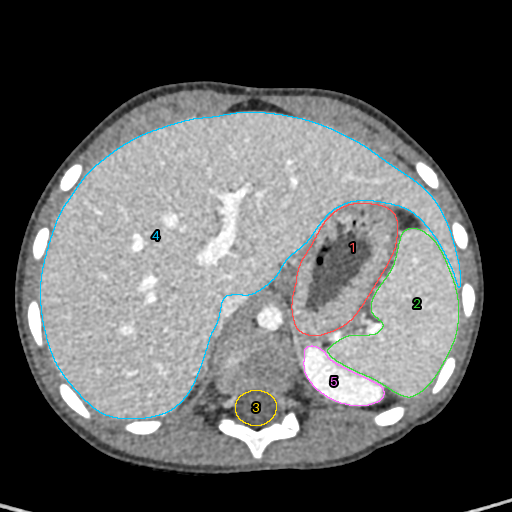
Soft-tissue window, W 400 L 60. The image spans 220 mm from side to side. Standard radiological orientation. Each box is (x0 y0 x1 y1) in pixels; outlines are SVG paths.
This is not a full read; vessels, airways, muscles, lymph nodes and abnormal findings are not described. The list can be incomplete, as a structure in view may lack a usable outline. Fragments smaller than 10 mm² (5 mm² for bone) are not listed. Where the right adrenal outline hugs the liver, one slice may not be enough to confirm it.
Axial CT, boy aged 6, with contrast.
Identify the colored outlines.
1: stomach
2: spleen
3: spinal canal
4: liver
5: left kidney
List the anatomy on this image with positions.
Spinal canal: (235 390 276 425)
Liver: outline M236 112L282 114L321 124L364 145L420 184L439 206L451 232L459 263L460 286H457L437 240L412 212L398 205L372 200L345 203L325 217L307 242L285 261L267 285L252 294H232L223 299L195 381L179 404L165 413L145 418L105 415L85 401L67 381L56 365L46 339L40 281L56 220L84 176L123 144L184 120Z
Spleen: outline M408 228L420 229L436 242L453 278L458 299V323L451 348L432 381L410 397L400 395L343 365L327 352L333 343L345 336L374 334L382 327L371 312V301L394 263L402 232Z
Stomach: outline M353 203L382 205L395 214V248L351 320L321 335L302 333L294 324L291 309L298 267L324 221L337 209Z
Right adrenal gland: outline M217 329L219 330V332L210 352L207 369L204 375L199 380V375L212 337Z
Left adrenal gland: (291 326 301 364)
Left kidney: outline M311 345L323 350L337 364L379 384L384 391L383 397L379 401L368 405H349L335 401L321 393L312 385L304 372V349Z
Skeleton: (28 301 42 345); (33 228 48 259); (60 164 81 190); (60 384 89 417); (126 421 160 434); outline M290 413L294 415L298 424V429L295 434L291 437L272 440L265 446L261 456L258 458L253 455L250 448L243 440L228 435L219 428L223 420H231L235 424L243 425L258 432L273 424H280Z; (374 407 403 425); (416 162 438 188); (432 358 454 393); (452 222 467 248); (462 284 474 316)
Outer skin contour: outline M194 81L318 88L358 98L392 119L430 155L452 185L470 219L481 259L483 303L477 337L465 373L452 397L435 416L395 442L348 465L321 471L272 470L221 476L184 475L136 467L104 455L74 432L48 403L32 375L18 332L14 290L20 247L42 192L73 149L121 104L155 87Z